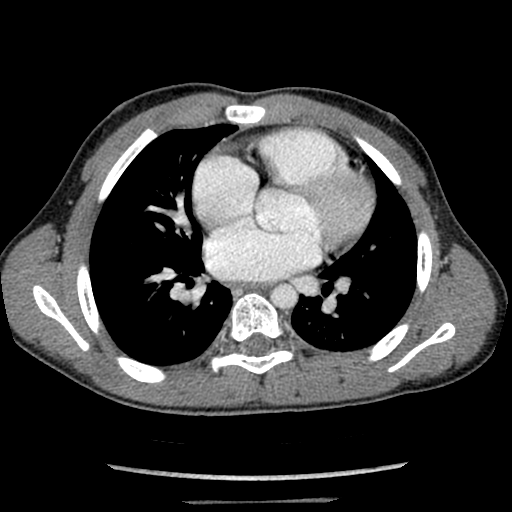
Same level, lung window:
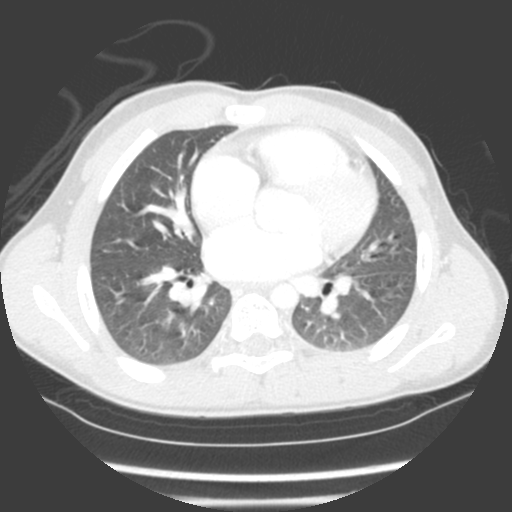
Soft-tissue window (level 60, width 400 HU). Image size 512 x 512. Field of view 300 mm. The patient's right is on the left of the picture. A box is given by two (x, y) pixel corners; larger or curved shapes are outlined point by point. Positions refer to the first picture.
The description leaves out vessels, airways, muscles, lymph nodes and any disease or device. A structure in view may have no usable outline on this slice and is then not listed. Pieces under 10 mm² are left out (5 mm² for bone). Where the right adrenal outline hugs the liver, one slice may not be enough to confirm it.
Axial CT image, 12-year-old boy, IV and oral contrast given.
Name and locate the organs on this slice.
[{"structure": "spinal canal", "location": ["(244, 333)-(271, 356)"]},
{"structure": "right lung", "location": ["outline (221, 125) (231, 126) (233, 130) (199, 158) (191, 176) (189, 200) (193, 222) (184, 205) (186, 188) (183, 186) (174, 192) (169, 191) (173, 205) (163, 207) (149, 203) (141, 211) (166, 216) (173, 223) (173, 232) (190, 241) (195, 227) (200, 235) (199, 257) (203, 269) (195, 275) (184, 275) (182, 271) (163, 265) (144, 277) (141, 283) (144, 286) (155, 284) (146, 303) (162, 283) (168, 282) (168, 297) (193, 312) (202, 304) (208, 286) (215, 282) (229, 291) (231, 304) (214, 337) (198, 355) (183, 361) (148, 363) (127, 353) (115, 341) (102, 318) (90, 275) (94, 229) (114, 187) (149, 144) (173, 130) (198, 130) with a hole (155, 219) (166, 227) (166, 234) (153, 225)"]},
{"structure": "left lung", "location": ["outline (371, 164) (384, 174) (409, 212) (415, 232) (413, 292) (393, 326) (372, 343) (361, 347) (320, 347) (295, 329) (292, 314) (302, 298) (319, 298) (319, 311) (323, 315) (335, 319) (340, 317) (338, 298) (345, 296) (356, 282) (344, 273) (333, 278) (325, 277) (323, 273) (358, 243) (376, 211) (378, 190)"]},
{"structure": "heart", "location": ["outline (274, 123) (316, 126) (352, 145) (364, 157) (371, 171) (376, 189) (375, 207) (356, 241) (330, 265) (313, 275) (276, 282) (222, 281) (211, 276) (204, 267) (203, 235) (192, 207) (194, 173) (206, 153) (230, 134) (248, 126)"]},
{"structure": "esophagus", "location": ["(243, 283)-(266, 289)"]},
{"structure": "skeleton", "location": ["outline (37, 285) (45, 290) (55, 300) (60, 311) (76, 332) (87, 343) (87, 349) (82, 349) (60, 322) (45, 314) (39, 308) (33, 294) (33, 288)", "outline (82, 266) (87, 271) (91, 292) (97, 311) (98, 326) (96, 332) (88, 325) (84, 317) (77, 293) (77, 277) (79, 270)", "outline (148, 129) (156, 135) (145, 144) (135, 155) (118, 177) (106, 196) (100, 199) (100, 190) (110, 170) (125, 151)", "outline (122, 357) (156, 368) (162, 373) (163, 378) (158, 382) (144, 382) (133, 378) (119, 364) (118, 358)", "outline (284, 350) (292, 355) (291, 358) (286, 361) (277, 363) (261, 373) (250, 371) (244, 367) (235, 364) (219, 366) (216, 370) (214, 370) (212, 367) (212, 360) (214, 358) (221, 358) (224, 356) (228, 356) (230, 354) (242, 354) (248, 357) (261, 357) (269, 355) (273, 352)", "(226, 105)-(264, 123)", "(231, 294)-(280, 341)", "outline (357, 138) (369, 144) (386, 158) (397, 172) (400, 178) (399, 183) (395, 183) (388, 177) (375, 161) (362, 148)", "outline (404, 324) (407, 326) (407, 329) (399, 343) (388, 354) (383, 357) (376, 360) (370, 359) (372, 350) (376, 344) (391, 331)", "outline (445, 323) (450, 323) (454, 327) (454, 334) (450, 338) (441, 342) (431, 343) (427, 345) (417, 352) (402, 366) (393, 371) (388, 370) (400, 361) (411, 350) (430, 338)", "(417, 233)-(432, 290)"]},
{"structure": "outer skin contour", "location": ["outline (187, 82) (206, 82) (248, 92) (290, 86) (333, 90) (373, 104) (403, 123) (422, 144) (453, 213) (493, 265) (507, 292) (501, 326) (487, 359) (468, 375) (442, 387) (372, 403) (314, 411) (204, 416) (159, 413) (112, 401) (24, 350) (14, 337) (1, 300) (1, 248) (35, 216) (85, 138) (113, 109) (148, 90)"]}]